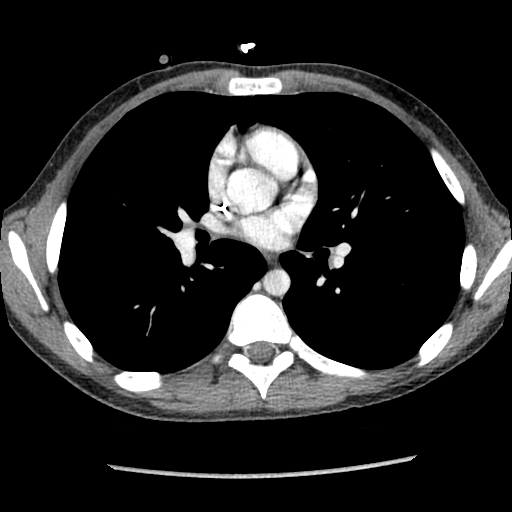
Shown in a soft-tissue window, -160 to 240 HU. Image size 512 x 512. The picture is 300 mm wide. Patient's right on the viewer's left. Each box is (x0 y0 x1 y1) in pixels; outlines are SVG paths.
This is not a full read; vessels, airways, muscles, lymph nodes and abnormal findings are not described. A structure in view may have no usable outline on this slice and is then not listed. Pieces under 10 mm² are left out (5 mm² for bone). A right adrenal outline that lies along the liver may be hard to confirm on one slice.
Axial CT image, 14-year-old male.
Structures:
Spinal canal: (246 341 274 362)
Right lung: outline M174 92H203L229 98L242 96L244 100L235 122L222 135L209 157L207 210L198 219H193L179 204L175 211L181 222L178 230L159 224L154 227L173 243L181 263L187 268L197 262L196 233L202 230L209 237L208 245L216 240H235L253 247L263 258L265 271L236 303L223 336L208 353L173 371H132L122 369L103 357L76 324L60 291L58 263L68 216V200L87 159L106 134L130 111L153 98Z with a hole M201 260L225 268L210 271L197 264Z with a hole M154 304L153 325L147 338L148 313Z; 129.6 cm²
Left lung: outline M315 92L353 96L382 108L396 118L427 151L461 214L463 249L459 287L451 309L410 357L389 367H357L324 355L296 332L284 309V297L292 285V278L282 265L281 255L293 251L305 258L316 259V251L300 249L298 241L318 202L320 183L312 161L295 137L270 123L257 120L249 125L246 122L255 113L256 96H296Z with a hole M366 185L358 214L351 220L349 212Z with a hole M340 241H347L352 251L342 267L330 272L325 261L328 251L321 246Z with a hole M320 270L328 279L319 288L315 280Z; 127.1 cm²
Heart: outline M253 125L272 126L289 135L302 148L315 175V203L294 241L282 251L260 249L227 234L214 219L209 204L208 174L214 150L231 128Z; 37.3 cm²
Esophagus: (266 254 277 267)
Bones: outline M10 232L15 233L19 237L25 248L30 271L47 306L46 309L42 307L35 290L29 280L15 264L12 258V253L8 241V235Z; outline M62 205L65 207V220L61 235L59 253L54 268L50 270L46 259L47 238L53 219L58 209Z; outline M66 323H69L77 328L89 342L91 346L90 360L83 358L71 344L64 329Z; (116 372 157 391); outline M286 351L292 354V362L271 381L267 387L265 397L263 398L257 386L241 371L234 368L228 363L234 354H240L245 356L248 360V363L251 365L268 367L273 364V361L277 356Z; (229 78 281 94); outline M256 294L269 298L280 309L291 332V339L297 336L316 354L355 368L361 373L359 375H341L318 369L301 357L288 341L283 343L256 340L248 343L247 347L233 343L229 336L234 330L232 322L236 308L246 298Z; outline M445 325H449L451 327L449 339L433 358L423 364H420L422 359V355L420 352L421 347L436 331Z; outline M433 152H436L441 157L455 176L463 193V201H459L453 195L444 181L434 161L432 154Z; (460 246 476 287); outline M509 241L511 252L506 267L492 280L483 293L478 298H476V292L481 285L488 270L502 248Z
Skin surface: outline M205 60H244L261 65L322 62L350 66L403 88L446 123L510 214V299L498 329L477 352L426 385L373 405L285 419L170 422L137 417L101 403L61 377L24 344L12 328L1 299V215L31 184L76 121L103 97L158 65Z